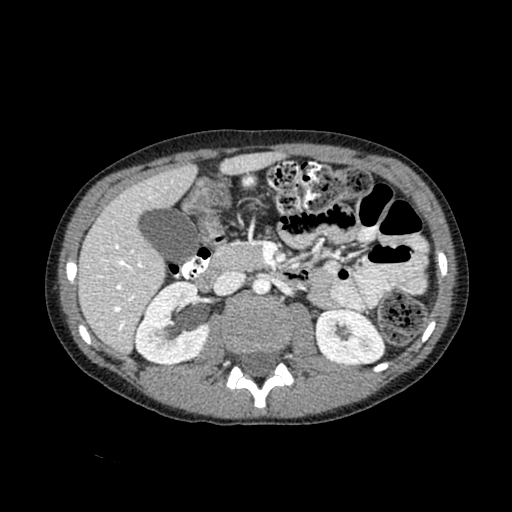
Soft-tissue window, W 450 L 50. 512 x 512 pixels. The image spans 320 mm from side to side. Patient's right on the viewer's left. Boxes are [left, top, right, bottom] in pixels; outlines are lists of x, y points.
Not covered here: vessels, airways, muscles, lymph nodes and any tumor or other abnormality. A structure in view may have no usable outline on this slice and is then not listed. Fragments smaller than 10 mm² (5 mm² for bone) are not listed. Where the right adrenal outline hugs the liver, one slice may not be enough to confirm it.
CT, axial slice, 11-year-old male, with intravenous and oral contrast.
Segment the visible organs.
[{"structure": "liver", "location": ["outline 187,164 195,165 197,172 174,203 146,209 137,217 137,227 163,261 165,274 139,317 131,350 117,351 101,340 82,311 78,292 82,245 99,215 124,191 152,176", "outline 275,151 281,152 285,155 284,157 256,169 232,174 225,173 220,169 221,164 228,158 246,154"], "area": "about 46.0 cm² on this slice"},
{"structure": "right kidney", "location": ["outline 180,281 193,284 196,293 190,303 171,313 170,318 173,323 166,327 165,337 173,340 183,332 191,332 205,324 207,334 193,357 177,363 158,363 139,351 136,346 136,333 152,299 165,287"], "area": "about 13.7 cm² on this slice"},
{"structure": "gallbladder", "location": ["[138, 209, 197, 263]"], "area": "about 9.3 cm² on this slice"},
{"structure": "large intestine", "location": ["outline 201,175 210,179 231,178 228,187 230,205 228,207 217,205 215,207 219,211 228,242 211,251 208,264 194,279 187,280 182,274 178,279 174,279 168,272 167,264 169,262 176,265 186,264 197,255 198,248 203,245 200,241 198,216 187,214 181,206 182,201 193,188 196,179", "outline 285,160 318,161 329,164 334,170 360,167 370,173 373,186 364,195 341,199 320,210 282,214 274,203 276,191 269,186 266,172", "[378, 289, 427, 346]"], "area": "about 37.2 cm² on this slice"},
{"structure": "duodenum", "location": ["outline 207,267 210,267 213,270 219,270 221,273 212,280 209,290 206,292 202,292 197,287 197,280", "[268, 266, 310, 285]"], "area": "about 3.5 cm² on this slice"},
{"structure": "pancreas", "location": ["[211, 244, 265, 270]"], "area": "about 4.6 cm² on this slice"},
{"structure": "spinal canal", "location": ["[243, 353, 277, 376]"]},
{"structure": "small intestine", "location": ["outline 378,182 385,182 397,191 423,221 421,233 429,243 427,286 418,296 399,287 390,288 381,295 376,307 364,313 346,307 321,309 306,296 312,283 312,268 320,267 328,260 345,266 353,264 373,245 361,240 331,245 322,234 309,248 296,250 287,246 278,235 278,219 283,215 320,212 339,202 354,211 358,199 367,195"], "area": "about 46.3 cm² on this slice"},
{"structure": "left kidney", "location": ["outline 342,309 352,310 362,315 375,327 383,342 383,352 378,359 369,363 346,364 333,361 322,353 316,338 318,320 327,311"], "area": "about 11.7 cm² on this slice"},
{"structure": "skeleton", "location": ["[66, 262, 76, 281]", "[79, 325, 90, 343]", "outline 281,363 285,366 291,375 293,381 289,385 284,384 282,386 274,386 265,396 265,405 263,407 257,407 254,404 255,398 247,388 231,389 227,386 228,378 231,371 234,367 237,367 242,373 242,375 246,379 251,380 260,390 265,382 275,374 275,369", "[374, 363, 387, 371]", "[422, 322, 435, 341]", "[438, 252, 447, 275]"]},
{"structure": "outer skin contour", "location": ["outline 218,129 322,130 363,138 403,155 438,187 461,234 469,288 465,312 453,338 435,363 414,383 368,409 332,421 306,425 220,425 172,419 138,405 95,380 71,358 52,327 44,291 50,246 66,208 89,180 121,158 168,138"]}]